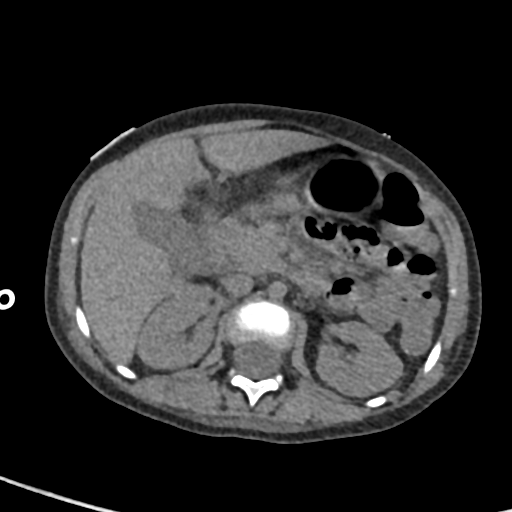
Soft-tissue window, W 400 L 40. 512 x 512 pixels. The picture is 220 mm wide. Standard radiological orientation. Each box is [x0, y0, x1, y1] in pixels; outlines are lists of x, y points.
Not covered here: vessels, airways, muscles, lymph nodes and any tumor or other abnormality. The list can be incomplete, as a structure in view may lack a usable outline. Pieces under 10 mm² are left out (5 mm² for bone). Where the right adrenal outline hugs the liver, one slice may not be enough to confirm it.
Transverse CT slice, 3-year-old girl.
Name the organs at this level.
Spinal canal, liver, gallbladder, stomach, pancreas, duodenum, small intestine, large intestine, right kidney and left kidney.
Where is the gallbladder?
Outline 139,202 155,204 164,208 192,229 199,240 206,262 206,266 201,272 189,274 173,269 168,258 141,236 133,214 134,205.
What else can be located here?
Spinal canal: [233, 342, 279, 379]
Liver: outline 178,138 191,140 197,149 199,163 210,174 209,179 193,186 177,208 136,200 131,216 139,237 160,252 169,268 183,275 185,282 148,313 137,333 131,359 124,363 101,345 84,307 81,260 86,230 103,190 117,170 134,156; outline 258,130 303,133 325,138 327,143 288,153 240,172 219,167 204,155 203,140 207,136
Stomach: outline 336,156 352,156 366,162 374,169 379,178 379,193 363,211 353,214 334,214 317,209 310,201 307,189 310,176 319,166
Pancreas: outline 254,220 276,222 284,228 289,246 285,252 279,254 286,263 286,266 281,271 269,274 249,274 235,269 233,246 236,232 242,223
Duodenum: outline 283,193 290,193 297,196 301,202 301,207 293,213 280,217 250,218 240,222 233,233 231,241 231,262 224,266 216,264 210,257 208,245 212,234 223,219 234,210 250,202; [286, 271, 320, 291]
Small intestine: outline 299,212 368,224 387,242 432,255 440,268 437,284 407,299 399,310 396,323 386,333 359,317 332,315 320,301 322,278 315,273 293,269 282,255 291,247 287,220
Large intestine: outline 208,181 222,182 232,189 229,205 222,218 210,232 206,243 207,255 210,261 216,267 225,269 225,272 220,275 203,274 208,267 206,253 200,237 194,229 186,207 186,199 190,193 195,188; [275, 155, 301, 175]; [309, 149, 330, 162]; outline 391,172 404,174 419,193 429,224 441,244 437,253 428,252 402,241 391,241 383,235 381,221 382,179; [400, 291, 441, 355]
Right kidney: outline 191,284 204,284 214,291 204,316 205,322 213,329 213,339 204,354 193,364 179,369 154,369 137,353 140,332 156,308
Left kidney: outline 350,320 361,322 374,330 402,363 402,373 393,384 366,397 347,396 334,390 316,371 316,360 322,342 320,331 329,323
Skeleton: [76, 309, 88, 335]; [118, 366, 134, 377]; outline 236,375 243,376 253,382 259,382 267,379 274,380 278,376 280,376 281,379 278,382 277,388 273,390 269,389 263,392 255,402 251,404 246,391 240,386 234,385 231,382 233,377; [238, 302, 289, 335]; [368, 397, 384, 406]; [425, 344, 440, 371]
Outer skin contour: outline 230,102 313,110 371,127 417,157 441,180 461,207 474,239 481,278 481,318 476,344 466,368 454,384 406,421 374,433 307,443 274,443 194,433 139,414 101,394 72,366 54,339 45,311 46,259 56,215 82,169 103,146 133,127 179,110